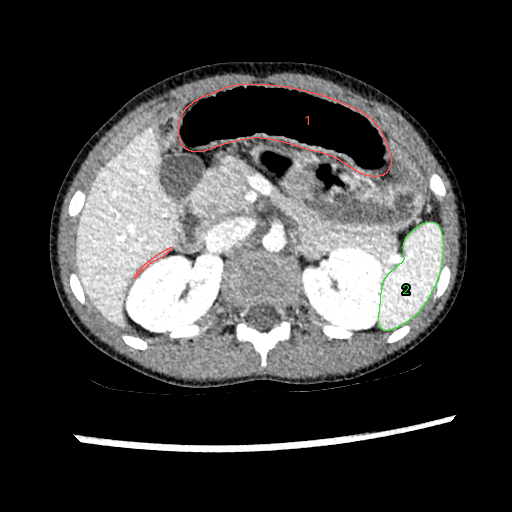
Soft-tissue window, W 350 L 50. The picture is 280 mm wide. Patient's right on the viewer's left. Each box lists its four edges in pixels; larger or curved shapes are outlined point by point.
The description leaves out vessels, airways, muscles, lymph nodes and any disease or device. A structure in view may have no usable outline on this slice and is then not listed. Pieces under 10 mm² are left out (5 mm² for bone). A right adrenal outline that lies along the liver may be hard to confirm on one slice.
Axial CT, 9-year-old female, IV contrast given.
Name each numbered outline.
1: small intestine
2: spleen
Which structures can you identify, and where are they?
- Spinal canal: left=245, top=304, right=279, bottom=331
- Liver: outline (147, 128) (152, 130) (158, 148) (155, 165) (157, 185) (174, 205) (172, 239) (168, 246) (146, 260) (133, 274) (123, 298) (126, 326) (123, 328) (105, 318) (86, 292) (77, 264) (77, 237) (82, 209) (97, 173) (119, 149)
- Gallbladder: left=156, top=153, right=205, bottom=203
- Spleen: outline (425, 222) (435, 222) (441, 230) (443, 255) (439, 276) (427, 301) (415, 316) (398, 327) (384, 330) (378, 324) (383, 280) (403, 260) (405, 237)
- Stomach: outline (257, 145) (335, 162) (376, 186) (413, 189) (423, 197) (423, 207) (411, 223) (391, 232) (365, 231) (331, 223) (301, 205) (257, 165) (251, 153)
- Pancreas: outline (227, 158) (236, 158) (252, 169) (247, 177) (247, 189) (243, 195) (243, 207) (238, 212) (224, 218) (200, 213) (196, 209) (192, 197) (208, 169); outline (277, 191) (315, 218) (328, 224) (361, 232) (394, 235) (397, 240) (397, 257) (393, 266) (384, 275) (384, 264) (380, 259) (369, 251) (354, 246) (336, 247) (318, 259) (307, 257) (298, 245) (292, 221) (269, 199)
- Duodenum: left=173, top=201, right=214, bottom=253
- Small intestine: outline (169, 247) (171, 247) (171, 249) (164, 256) (150, 263) (134, 278) (139, 268) (155, 255); outline (238, 84) (269, 84) (305, 90) (363, 112) (377, 124) (385, 139) (391, 157) (389, 169) (383, 175) (364, 175) (328, 154) (259, 137) (231, 141) (204, 151) (184, 148) (178, 135) (178, 123) (184, 109) (202, 96)
- Large intestine: left=154, top=109, right=179, bottom=151; outline (389, 139) (394, 140) (405, 148) (417, 162) (428, 183) (428, 192) (426, 194) (399, 181) (396, 176) (394, 161) (388, 142)
- Right kidney: outline (208, 252) (220, 257) (223, 266) (217, 295) (200, 318) (181, 328) (157, 333) (144, 328) (128, 315) (125, 304) (129, 289) (147, 268) (173, 255) (180, 255) (192, 263) (200, 254)
- Left kidney: outline (339, 248) (363, 250) (382, 264) (377, 316) (375, 323) (369, 328) (354, 330) (331, 323) (314, 309) (304, 292) (304, 269) (307, 266) (317, 267) (332, 251)
- Skeleton: left=68, top=191, right=84, bottom=215; left=69, top=274, right=84, bottom=303; left=123, top=335, right=147, bottom=349; left=170, top=324, right=198, bottom=337; outline (283, 322) (287, 322) (289, 324) (289, 335) (286, 339) (285, 338) (282, 340) (278, 340) (274, 346) (267, 351) (265, 365) (262, 365) (262, 356) (256, 350) (253, 344) (247, 340) (240, 340) (237, 336) (237, 327) (241, 323) (260, 333) (267, 334) (274, 328) (278, 327); left=324, top=325, right=351, bottom=338; left=388, top=326, right=409, bottom=342; left=430, top=174, right=445, bottom=195; left=436, top=267, right=450, bottom=296
- Outer skin contour: outline (224, 62) (300, 62) (324, 66) (357, 78) (405, 109) (425, 129) (447, 160) (457, 181) (465, 213) (467, 247) (461, 284) (441, 322) (415, 347) (380, 369) (354, 379) (317, 385) (254, 381) (198, 389) (177, 387) (144, 375) (105, 354) (77, 329) (66, 313) (52, 276) (50, 225) (58, 191) (72, 162) (90, 137) (144, 89) (180, 72)